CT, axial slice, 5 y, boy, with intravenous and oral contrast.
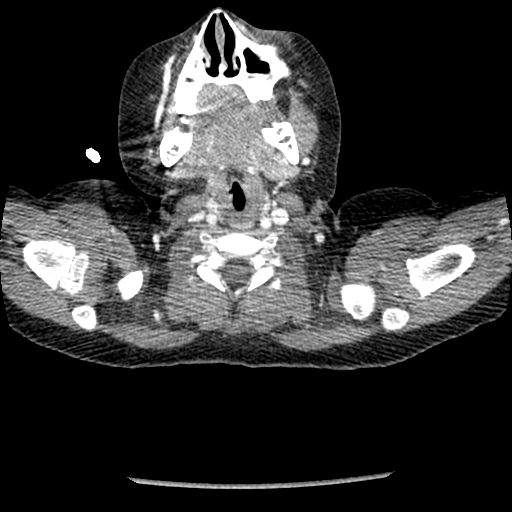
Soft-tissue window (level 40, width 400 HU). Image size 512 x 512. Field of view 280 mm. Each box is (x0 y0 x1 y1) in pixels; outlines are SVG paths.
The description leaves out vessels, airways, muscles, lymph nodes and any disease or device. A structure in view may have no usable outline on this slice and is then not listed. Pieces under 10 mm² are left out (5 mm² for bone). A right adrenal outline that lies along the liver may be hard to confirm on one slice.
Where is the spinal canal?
At (223 260 250 286).
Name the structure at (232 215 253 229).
Esophagus.
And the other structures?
Bones: (24 240 87 294); (72 306 95 328); (118 271 142 298); (159 129 191 166); outline M212 10L224 13L253 44L272 48L273 54L287 71L273 83L267 99L255 101L235 82H204L195 94L193 112L189 115L179 113L176 109L178 81L195 37Z; outline M203 232L214 239L221 236L243 234L255 240H262L272 232L276 239L274 245L268 251L277 253L280 263L279 265L271 264L272 273L270 276L263 283L249 290L251 279L257 271L253 265L241 257L229 259L225 262L219 261L215 267L217 278L223 288L222 290L219 289L202 279L197 269L191 264L195 254L206 255L208 253L203 248L204 244L200 239V234Z; outline M284 123H287L290 126L293 134V139L297 149L296 163H292L285 153L280 148L270 143L264 135V129H273L276 124Z; (270 280 279 288); (342 284 374 319); (383 308 408 329); outline M457 244L468 247L473 253L471 263L460 275L423 296L410 280L406 261L408 259L414 260L422 258L442 249L443 246Z
Skin surface: outline M217 5L255 26L296 33L309 41L322 57L333 81L340 112L337 190L341 196L376 188L402 187L438 198L487 191L503 199L510 211V298L496 318L404 361L352 370L230 364L113 367L43 347L13 327L1 299V211L7 199L16 191L42 194L78 180L118 178L122 173L117 139L118 107L128 68L145 49L197 23L202 15Z